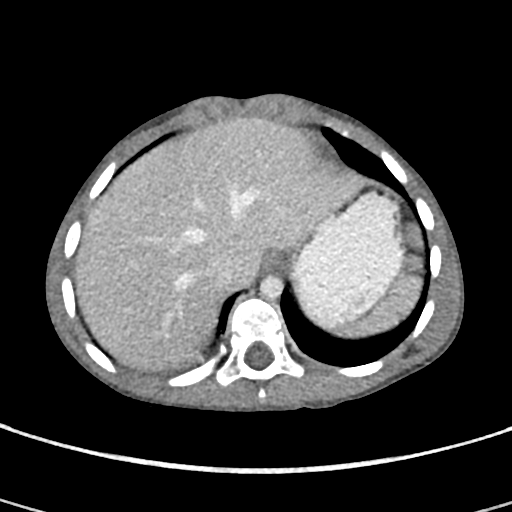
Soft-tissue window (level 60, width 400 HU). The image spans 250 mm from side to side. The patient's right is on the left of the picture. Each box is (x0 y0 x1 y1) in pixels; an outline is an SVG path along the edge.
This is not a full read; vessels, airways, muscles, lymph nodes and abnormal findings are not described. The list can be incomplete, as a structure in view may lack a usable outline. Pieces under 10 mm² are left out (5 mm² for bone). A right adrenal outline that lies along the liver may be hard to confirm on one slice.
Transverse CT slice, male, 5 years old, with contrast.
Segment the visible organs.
| Structure | Location |
|---|---|
| Spinal canal | (246 343 271 369) |
| Right lung | (221 302 230 325) |
| Left lung | outline M285 292L300 317L312 329L327 338L346 343L369 341L390 333L410 317L420 301L422 306L411 330L386 353L372 361L358 365H335L317 359L300 348L292 336L282 312L281 302Z; outline M326 129L347 140H350L378 158L397 181L403 193L402 194L397 191L383 181L363 173L349 165L341 157L337 149L325 135L324 131Z |
| Esophagus | (261 250 288 274) |
| Liver | outline M244 116L267 118L298 129L334 164L367 181L310 228L293 249H268L263 254L253 282L229 293L220 302L207 346L196 360L169 370H146L121 363L99 343L80 309L75 264L86 222L114 180L143 155L189 130Z |
| Spleen | outline M408 222L417 223L423 243L422 282L417 301L412 309L400 322L377 333L357 337H344L332 333L333 330L368 315L393 287L406 260L405 224Z |
| Stomach | outline M372 182L389 188L397 196L404 242L401 269L386 294L367 314L335 328L320 327L308 318L300 305L286 272L288 262L310 230Z |
| Skeleton | (62 279 74 316); (64 222 80 256); (86 344 114 371); (90 163 115 197); outline M212 359H215V361L211 371L199 381L189 385L170 384V380L173 378L198 368Z; outline M251 299H258L268 304L277 313L281 320V327L278 330L283 333V345L289 357L303 369L300 376L288 373H277L266 379L241 376L226 385L217 380L218 371L232 352L231 339L235 333L232 330L234 311L241 303Z with a hole M258 339L266 343L274 354V360L260 371L250 368L243 361L246 348Z; (220 346 225 353); (259 390 265 397); (340 362 381 376); (382 152 406 182); (414 301 433 336); (416 199 433 229); (430 246 441 276) |
| Outer skin contour | outline M260 94H289L349 115L378 134L423 179L447 221L459 255L463 313L457 332L449 346L418 371L368 395L327 409L307 406L288 411L201 409L154 403L117 393L70 354L50 318L46 303V269L60 223L96 165L135 128L198 98L253 97Z |